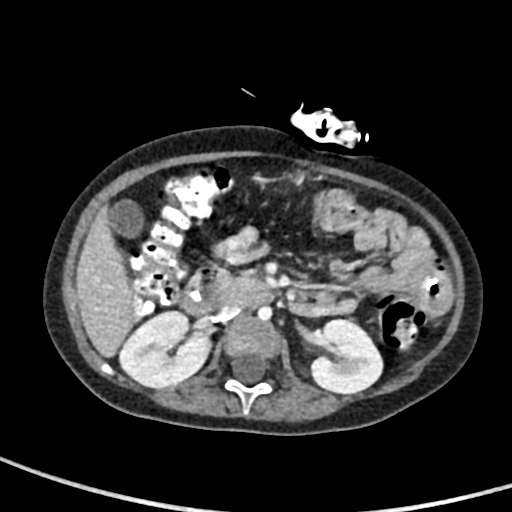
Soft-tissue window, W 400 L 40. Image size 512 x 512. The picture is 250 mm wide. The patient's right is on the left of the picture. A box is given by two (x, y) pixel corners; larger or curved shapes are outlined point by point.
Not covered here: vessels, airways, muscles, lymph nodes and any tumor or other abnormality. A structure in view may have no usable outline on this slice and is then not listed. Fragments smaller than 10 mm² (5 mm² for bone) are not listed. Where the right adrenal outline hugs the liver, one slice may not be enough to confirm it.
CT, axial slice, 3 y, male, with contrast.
Structures:
The vertebral canal is at (232, 355)-(264, 384). Liver at outline (104, 206) (107, 208) (109, 227) (125, 254) (134, 312) (126, 337) (111, 357) (102, 355) (88, 336) (76, 289) (84, 244) (98, 212). Gallbladder at (109, 199)-(144, 238). Stomach: (292, 172)-(305, 185). Duodenum at outline (205, 266) (223, 268) (229, 271) (232, 276) (248, 277) (263, 282) (270, 288) (273, 298) (271, 301) (254, 307) (225, 305) (207, 314) (189, 315) (180, 307) (181, 294) (192, 275). The small bowel is at (210, 224)-(271, 265); (238, 268)-(257, 277); (289, 289)-(358, 318); outline (376, 208) (401, 214) (410, 225) (422, 228) (427, 234) (451, 277) (454, 298) (448, 313) (430, 321) (421, 301) (407, 291) (370, 293) (332, 278) (332, 273) (358, 273) (370, 265) (378, 265) (390, 274) (394, 272) (391, 262) (398, 255) (394, 250) (357, 251) (354, 248) (356, 232) (368, 232) (376, 227). Large bowel: outline (215, 163) (223, 164) (229, 170) (235, 187) (227, 197) (219, 220) (197, 225) (183, 237) (181, 258) (190, 267) (190, 274) (181, 288) (178, 308) (160, 311) (134, 326) (136, 309) (128, 259) (154, 224) (158, 213) (158, 190) (170, 176); (312, 188)-(374, 234); (372, 292)-(427, 351). Right kidney at outline (170, 311) (182, 314) (186, 323) (165, 352) (167, 356) (173, 357) (180, 345) (194, 334) (209, 337) (209, 353) (201, 367) (179, 383) (163, 387) (144, 385) (122, 368) (120, 350) (140, 326) (153, 317). The left kidney is at outline (335, 319) (345, 319) (357, 324) (367, 334) (381, 356) (382, 370) (379, 377) (370, 386) (355, 393) (343, 394) (329, 391) (318, 385) (312, 377) (311, 364) (316, 358) (324, 357) (334, 364) (344, 359) (341, 350) (327, 342) (322, 332) (324, 326). Bone at (102, 364)-(111, 373); outline (229, 380) (235, 380) (246, 388) (252, 388) (260, 383) (266, 383) (271, 388) (271, 390) (267, 393) (259, 393) (252, 400) (249, 411) (247, 413) (244, 413) (242, 405) (243, 402) (240, 395) (236, 391) (227, 389) (225, 386) (225, 384). Body surface (skin) at outline (234, 125) (277, 129) (311, 150) (335, 152) (352, 158) (372, 156) (387, 160) (418, 178) (449, 208) (475, 253) (481, 273) (483, 304) (475, 344) (462, 367) (443, 386) (402, 411) (364, 427) (308, 435) (267, 435) (198, 429) (131, 415) (101, 400) (72, 372) (50, 337) (43, 310) (46, 265) (66, 212) (105, 167) (133, 148) (178, 132).